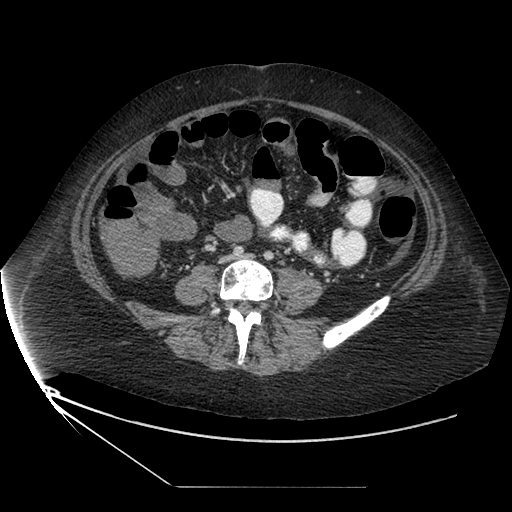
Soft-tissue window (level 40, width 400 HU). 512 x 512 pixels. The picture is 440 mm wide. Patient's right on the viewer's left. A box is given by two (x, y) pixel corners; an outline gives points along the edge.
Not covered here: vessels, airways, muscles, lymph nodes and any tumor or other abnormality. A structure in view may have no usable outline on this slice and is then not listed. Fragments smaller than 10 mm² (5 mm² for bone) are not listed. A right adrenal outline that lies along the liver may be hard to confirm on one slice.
Axial CT image, male, 16 years old, with intravenous and oral contrast.
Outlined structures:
[{"structure": "large intestine", "location": ["outline (136, 163) (145, 164) (147, 175) (144, 183) (135, 188) (136, 222) (142, 230) (159, 240) (159, 246) (155, 270) (144, 277) (129, 279) (120, 277) (110, 264) (100, 242) (97, 216) (104, 195) (115, 177)", "outline (387, 176) (391, 176) (408, 184) (413, 191) (417, 205) (412, 229) (409, 235) (399, 243) (390, 243) (383, 239) (377, 227) (377, 209) (381, 197) (382, 181)"]},
{"structure": "small intestine", "location": ["outline (146, 184) (150, 184) (174, 198) (178, 210) (193, 219) (197, 231) (191, 239) (184, 241) (163, 239) (142, 226) (138, 213) (140, 205) (139, 190)", "outline (237, 108) (255, 110) (262, 121) (281, 117) (292, 127) (303, 118) (319, 119) (328, 128) (324, 143) (331, 152) (356, 133) (368, 136) (380, 147) (387, 168) (379, 178) (371, 216) (362, 228) (365, 250) (359, 260) (341, 268) (319, 267) (283, 241) (259, 238) (256, 222) (248, 209) (246, 187) (252, 153) (259, 144) (263, 144) (267, 151) (267, 168) (275, 173) (271, 194) (276, 200) (290, 202) (298, 210) (316, 196) (313, 185) (320, 181) (316, 165) (306, 182) (299, 185) (290, 183) (297, 172) (291, 163) (292, 156) (286, 155) (284, 150) (278, 152) (272, 141) (261, 138) (260, 131) (244, 139) (226, 134) (217, 140) (204, 139) (197, 145) (185, 141) (175, 154) (188, 175) (185, 184) (173, 187) (157, 177) (147, 151) (158, 132) (178, 128) (207, 114)", "outline (237, 214) (243, 214) (247, 216) (251, 221) (253, 227) (253, 235) (251, 238) (239, 242) (226, 242) (217, 237) (212, 232) (212, 226) (216, 222) (224, 219) (232, 220)"]},
{"structure": "bones", "location": ["outline (240, 259) (257, 262) (269, 271) (272, 281) (272, 293) (269, 297) (254, 300) (247, 298) (246, 295) (242, 296) (245, 299) (224, 299) (220, 296) (219, 291) (224, 270)", "outline (230, 308) (233, 308) (238, 311) (244, 319) (251, 312) (258, 312) (261, 316) (260, 323) (254, 323) (250, 328) (245, 354) (243, 357) (243, 361) (240, 364) (238, 363) (240, 350) (236, 327) (227, 318) (230, 312)", "outline (385, 296) (389, 298) (387, 305) (383, 311) (371, 321) (356, 330) (333, 347) (328, 348) (323, 344) (324, 335) (328, 330) (335, 326) (345, 323)"]},
{"structure": "skin surface", "location": ["outline (278, 62) (317, 66) (366, 84) (412, 118) (436, 146) (509, 284) (499, 333) (485, 366) (426, 397) (386, 411) (308, 421) (231, 419) (207, 411) (179, 409) (77, 375) (61, 375) (38, 382) (22, 355) (6, 314) (0, 290) (0, 267) (29, 231) (75, 157) (115, 112) (164, 80) (220, 64)"]}]